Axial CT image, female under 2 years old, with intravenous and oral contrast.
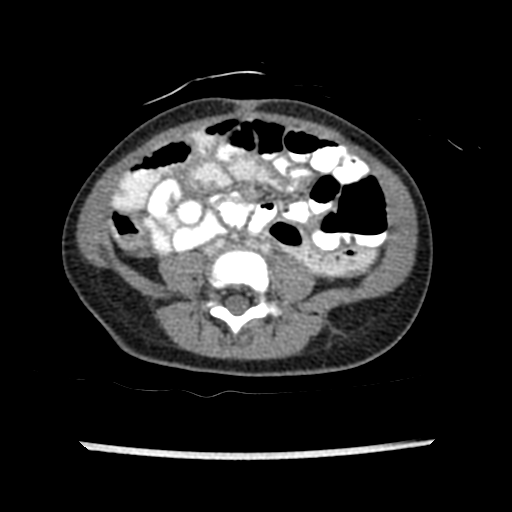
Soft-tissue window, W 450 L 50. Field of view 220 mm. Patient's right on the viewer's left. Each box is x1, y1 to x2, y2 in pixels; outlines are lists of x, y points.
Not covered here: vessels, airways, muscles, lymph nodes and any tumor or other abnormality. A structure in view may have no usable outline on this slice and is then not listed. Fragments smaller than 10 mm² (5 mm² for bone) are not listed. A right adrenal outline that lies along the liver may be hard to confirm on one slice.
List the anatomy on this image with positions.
Small intestine: outline [231, 119, 279, 120, 339, 140, 353, 148, 381, 182, 387, 207, 384, 242, 376, 247, 341, 247, 334, 252, 325, 252, 313, 247, 308, 235, 294, 222, 272, 221, 259, 233, 230, 231, 188, 251, 153, 253, 141, 219, 132, 211, 112, 207, 119, 176, 131, 164, 161, 145]. Large intestine: x1=108 y1=211 x2=147 y2=253; outline [278, 222, 290, 222, 300, 228, 311, 246, 319, 252, 334, 252, 346, 247, 373, 247, 377, 250, 377, 256, 371, 262, 367, 272, 361, 276, 325, 276, 300, 262, 264, 234, 268, 227]. Bones at outline [261, 303, 263, 303, 268, 308, 273, 306, 279, 312, 274, 314, 271, 311, 268, 311, 262, 317, 252, 318, 243, 324, 236, 332, 233, 331, 231, 327, 223, 319, 212, 315, 210, 312, 213, 307, 221, 306, 227, 309, 234, 316, 240, 316, 251, 307, 257, 306]; x1=213 y1=251 x2=268 y2=290. Skin surface: outline [198, 98, 289, 98, 314, 104, 366, 132, 409, 173, 427, 210, 433, 261, 419, 311, 392, 347, 356, 367, 319, 375, 236, 377, 200, 373, 158, 365, 131, 355, 86, 308, 68, 279, 62, 259, 64, 224, 78, 191, 102, 159, 143, 122, 171, 106].